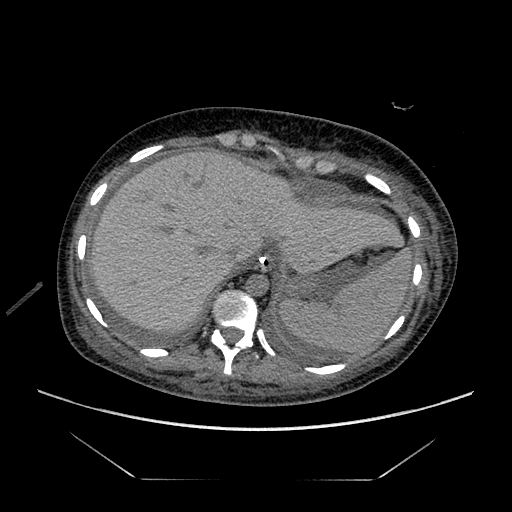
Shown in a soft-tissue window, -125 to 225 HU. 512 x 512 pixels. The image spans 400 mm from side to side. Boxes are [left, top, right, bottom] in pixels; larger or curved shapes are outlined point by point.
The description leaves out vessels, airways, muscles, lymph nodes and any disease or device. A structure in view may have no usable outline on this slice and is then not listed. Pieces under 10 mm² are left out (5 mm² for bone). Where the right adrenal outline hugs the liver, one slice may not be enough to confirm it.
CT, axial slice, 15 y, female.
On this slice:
Spinal canal: [222, 327, 241, 343]. The esophagus is at [254, 253, 275, 272]. Liver at outline 194,151 230,156 280,177 308,208 320,211 351,208 379,216 398,230 404,244 368,243 320,269 305,273 288,265 279,244 266,236 255,253 235,262 208,293 199,317 192,325 177,332 158,332 140,327 121,316 97,288 92,261 94,234 106,205 130,178 165,158. The spleen is at outline 407,248 410,249 410,263 401,303 385,331 366,348 347,352 324,347 298,337 285,326 279,310 284,298 303,304 330,306 332,297 341,288. The stomach is at [285, 274, 319, 298]. Skeleton at [78, 236, 85, 257]; outline 88,300 90,300 96,307 101,315 103,323 98,321 90,311 87,304; outline 103,184 105,185 104,192 95,203 91,203 90,200 93,193; outline 155,146 159,147 156,151 137,161 132,161 132,157 138,152; [142, 349, 166, 356]; outline 245,296 253,301 256,309 253,331 251,335 251,344 245,347 241,347 239,349 231,361 231,371 229,373 226,373 224,371 226,363 224,354 213,342 212,335 217,330 223,338 224,344 228,348 233,349 236,347 237,343 243,337 244,331 233,325 224,325 223,322 235,320 243,315 247,306 246,302 243,299; outline 259,330 263,333 263,337 272,350 272,353 269,353 264,347 262,341 258,336; outline 337,364 341,364 343,366 342,368 331,373 315,373 309,369; outline 368,176 373,176 384,182 388,187 389,191 382,191 373,185 367,179; [387, 317, 403, 336]; [408, 218, 419, 236]; [413, 265, 421, 283]. The outer skin contour is at outline 215,106 290,112 365,130 405,153 436,190 455,231 455,276 449,294 425,336 409,356 384,377 357,391 316,403 278,407 226,405 170,395 131,381 89,361 69,341 58,304 58,248 66,216 85,177 115,142 137,127 176,112.